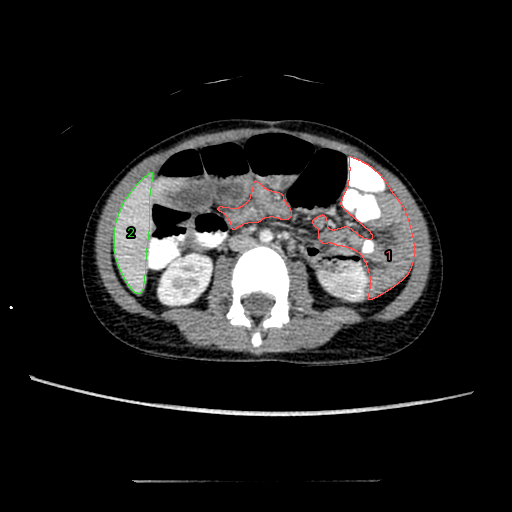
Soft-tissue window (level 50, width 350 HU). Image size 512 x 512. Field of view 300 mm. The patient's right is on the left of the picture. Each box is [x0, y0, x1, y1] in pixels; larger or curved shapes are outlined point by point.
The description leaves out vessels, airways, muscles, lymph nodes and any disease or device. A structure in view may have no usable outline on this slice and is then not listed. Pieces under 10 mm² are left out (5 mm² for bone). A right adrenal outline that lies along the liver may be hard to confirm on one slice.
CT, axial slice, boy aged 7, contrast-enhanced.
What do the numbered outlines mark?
1: small bowel
2: liver
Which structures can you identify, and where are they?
Liver: outline 149,172 152,172 152,181 149,196 149,231 145,275 143,289 140,293 136,293 127,284 118,267 114,253 114,227 123,201 135,185
Large bowel: outline 273,131 292,134 346,153 346,183 335,212 305,215 295,210 281,191 254,178 249,194 239,205 211,204 211,208 220,213 229,226 229,233 222,243 209,249 190,250 169,261 161,270 150,269 152,192 161,163 169,155 185,148; outline 306,241 314,242 322,247 334,246 350,250 359,256 367,274 367,293 361,302 336,297 322,287 316,271 301,253 300,246
Right kidney: [157, 253, 212, 306]
Small bowel: outline 255,180 265,188 281,193 291,210 291,216 288,219 280,219 272,216 265,217 258,222 244,223 235,229 232,229 227,217 217,208 219,206 237,208 244,204 250,197 253,182; outline 349,156 371,166 385,180 405,210 414,243 413,262 408,274 372,299 367,298 370,277 362,256 349,247 322,243 318,229 312,223 322,214 330,229 347,226 364,238 372,237 340,204 349,179
Bone: outline 261,247 267,247 274,251 285,265 289,280 288,320 280,327 264,327 263,323 271,316 271,309 276,300 272,294 257,290 242,294 239,298 244,310 243,314 249,320 249,326 234,325 227,316 233,303 234,268 246,251; [252, 333, 261, 346]
Body surface (skin): outline 227,119 306,121 337,128 375,149 408,180 433,219 443,260 441,290 435,311 425,329 409,346 385,359 342,365 301,366 251,361 200,363 140,353 123,344 103,326 88,302 81,272 84,232 98,199 111,181 145,150 194,126